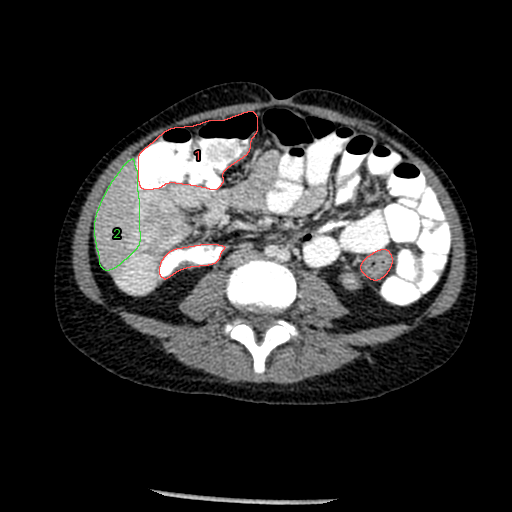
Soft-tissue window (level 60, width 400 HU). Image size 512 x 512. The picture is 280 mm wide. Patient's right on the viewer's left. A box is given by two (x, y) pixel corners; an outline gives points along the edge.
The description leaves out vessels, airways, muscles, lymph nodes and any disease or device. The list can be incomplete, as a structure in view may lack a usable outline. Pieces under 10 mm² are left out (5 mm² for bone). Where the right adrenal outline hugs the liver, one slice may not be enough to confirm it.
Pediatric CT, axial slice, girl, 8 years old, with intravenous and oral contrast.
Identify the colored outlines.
1: large intestine
2: liver
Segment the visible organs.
Liver: outline (132, 158) (137, 170) (140, 241) (137, 248) (119, 265) (105, 270) (99, 264) (96, 248) (95, 216) (111, 181) (122, 166); about 11.1 cm² on this slice
Small intestine: outline (268, 106) (299, 108) (354, 124) (402, 152) (419, 167) (441, 205) (450, 231) (445, 267) (422, 296) (403, 306) (394, 305) (382, 296) (380, 288) (394, 268) (394, 253) (388, 245) (374, 250) (346, 250) (325, 265) (309, 267) (301, 250) (291, 243) (237, 237) (206, 238) (171, 246) (159, 258) (157, 285) (144, 295) (131, 295) (116, 283) (112, 273) (126, 263) (142, 243) (141, 192) (174, 185) (209, 192) (221, 190) (228, 172) (254, 149) (260, 132) (261, 113); about 100.6 cm² on this slice
Large intestine: outline (247, 111) (256, 114) (257, 131) (247, 154) (223, 172) (223, 182) (217, 189) (174, 182) (153, 189) (140, 187) (138, 155) (164, 131) (208, 120) (223, 120); outline (200, 244) (218, 244) (225, 247) (221, 252) (219, 259) (215, 263) (187, 267) (177, 271) (165, 279) (160, 276) (160, 262) (169, 251) (176, 248); outline (380, 249) (386, 249) (389, 251) (392, 257) (392, 263) (389, 270) (383, 277) (377, 280) (373, 280) (367, 277) (361, 271) (360, 265) (367, 256); about 25.3 cm² on this slice
Left kidney: (341, 272)-(360, 289)
Skeleton: outline (280, 321) (283, 321) (292, 326) (296, 333) (293, 335) (291, 334) (287, 340) (279, 343) (272, 348) (265, 357) (263, 363) (263, 371) (257, 372) (254, 369) (254, 359) (251, 352) (243, 343) (233, 338) (226, 330) (226, 327) (229, 326) (233, 328) (240, 324) (248, 326) (252, 331) (255, 343) (260, 346) (265, 339) (267, 331) (273, 326) (279, 325) (280, 324) (278, 322); outline (256, 260) (268, 261) (283, 266) (290, 272) (295, 281) (295, 296) (289, 305) (285, 307) (272, 307) (263, 304) (260, 306) (254, 302) (239, 303) (230, 300) (227, 289) (230, 286) (234, 271)
Outer skin contour: outline (228, 82) (250, 82) (279, 98) (315, 89) (347, 96) (404, 131) (449, 177) (465, 206) (473, 230) (477, 279) (467, 331) (456, 351) (437, 369) (409, 385) (371, 399) (323, 405) (264, 404) (178, 393) (134, 383) (104, 369) (67, 339) (56, 314) (54, 270) (61, 227) (78, 188) (97, 162) (135, 128) (195, 92)